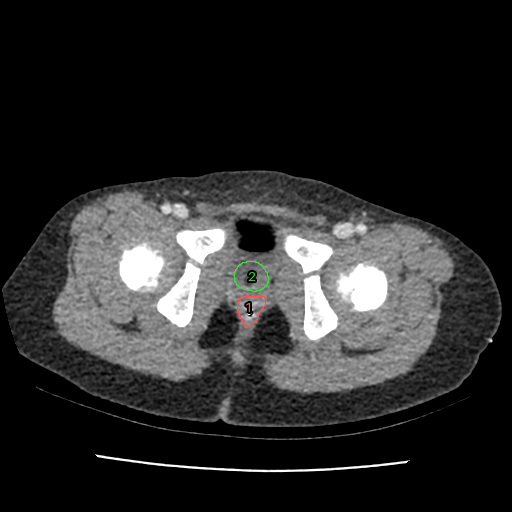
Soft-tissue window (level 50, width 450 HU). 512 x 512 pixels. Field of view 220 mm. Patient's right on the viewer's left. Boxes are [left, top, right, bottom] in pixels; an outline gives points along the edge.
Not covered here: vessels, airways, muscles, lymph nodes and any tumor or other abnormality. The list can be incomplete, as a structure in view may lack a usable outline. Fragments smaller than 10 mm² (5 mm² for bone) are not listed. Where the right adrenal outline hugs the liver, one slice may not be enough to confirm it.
Axial CT image, 3-year-old male, IV contrast given.
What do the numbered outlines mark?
1: rectum
2: urinary bladder
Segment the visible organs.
Small intestine at outline 237,214 267,218 280,223 284,227 284,234 280,244 281,263 273,273 262,262 256,259 232,259 230,257 232,244 227,230 227,223 230,217. The urinary bladder is at outline 246,261 258,262 263,266 267,272 268,282 262,289 256,291 243,289 239,287 234,281 233,275 235,269 239,264. Rectum: outline 241,296 264,296 266,299 265,305 259,312 257,319 249,326 246,326 242,322 238,314 237,302. Bones at outline 141,243 144,243 152,250 159,250 164,259 164,264 158,276 155,290 147,293 137,292 130,289 122,281 119,275 119,261 124,250 130,249; outline 188,262 199,268 200,272 194,294 193,313 191,319 187,324 181,327 172,323 162,314 157,308 157,303 177,283 183,275; outline 214,228 218,228 224,232 223,244 216,251 209,253 204,258 203,263 201,264 191,258 176,239 176,235 179,232 185,230 200,231; outline 289,235 294,235 308,241 325,244 331,248 332,253 318,269 304,273 301,265 289,256 285,249 286,238; outline 312,275 319,276 321,290 329,306 337,316 337,325 335,328 316,340 310,339 303,329 305,313 304,279; outline 359,263 372,265 381,270 386,276 388,284 386,297 380,306 372,310 355,310 337,291 337,280 340,274 348,274. Skin surface at outline 234,170 282,172 325,182 380,206 434,224 468,246 483,261 495,282 500,316 490,342 466,378 441,397 368,421 299,429 246,428 163,418 104,401 82,391 23,353 2,304 1,289 44,226 64,205 82,194 107,186.